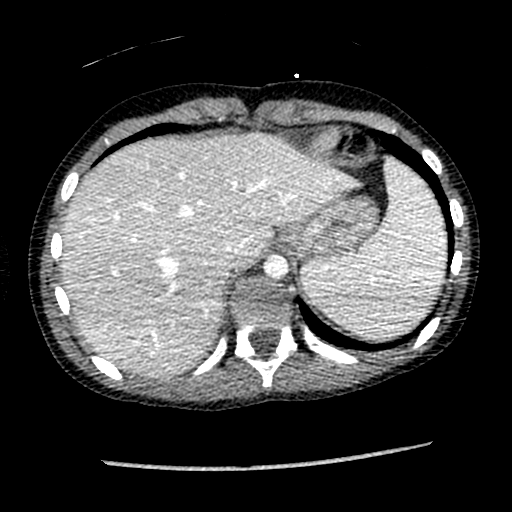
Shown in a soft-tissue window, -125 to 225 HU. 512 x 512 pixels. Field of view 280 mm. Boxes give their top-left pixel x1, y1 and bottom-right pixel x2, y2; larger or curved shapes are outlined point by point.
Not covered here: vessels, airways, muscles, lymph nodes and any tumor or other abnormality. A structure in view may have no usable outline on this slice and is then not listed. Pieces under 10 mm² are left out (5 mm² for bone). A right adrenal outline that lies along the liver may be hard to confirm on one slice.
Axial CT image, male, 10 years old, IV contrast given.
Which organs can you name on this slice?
Liver, right lung, spinal canal, stomach, spleen and left lung.
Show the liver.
Outline [256, 132, 271, 134, 306, 157, 339, 170, 360, 184, 307, 216, 276, 228, 264, 255, 229, 280, 217, 335, 210, 349, 196, 364, 165, 379, 148, 379, 128, 373, 97, 353, 86, 340, 64, 287, 63, 224, 75, 189, 102, 160, 141, 140, 156, 137, 208, 138].
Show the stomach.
Outline [358, 195, 368, 195, 374, 201, 379, 219, 375, 228, 356, 248, 344, 253, 320, 254, 303, 259, 289, 257, 278, 248, 277, 235, 281, 230, 306, 222, 333, 204].
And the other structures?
Right lung: x1=134 y1=124 x2=174 y2=138
Spinal canal: x1=250 y1=328 x2=279 y2=353
Spleen: outline [387, 154, 414, 170, 434, 193, 445, 224, 448, 259, 438, 297, 421, 323, 402, 336, 370, 341, 335, 323, 310, 301, 300, 282, 299, 267, 307, 259, 349, 254, 362, 246, 377, 229, 387, 206, 381, 164]
Left lung: outline [302, 305, 305, 305, 327, 327, 344, 337, 347, 337, 353, 341, 365, 345, 365, 347, 358, 348, 340, 345, 321, 337, 309, 326, 305, 320, 301, 309]; outline [383, 134, 397, 138, 412, 149, 418, 154, 434, 173, 447, 201, 447, 215, 445, 214, 431, 185, 413, 167, 396, 156, 390, 148, 383, 145]
Bones: x1=51 y1=233 x2=61 y2=258; x1=55 y1=286 x2=69 y2=313; x1=61 y1=173 x2=78 y2=199; outline [93, 357, 100, 357, 111, 363, 119, 372, 121, 377, 114, 379, 101, 371, 93, 362]; outline [222, 338, 225, 341, 225, 349, 219, 359, 205, 371, 199, 371, 198, 369, 214, 353]; x1=235 y1=328 x2=254 y2=359; outline [284, 328, 287, 328, 289, 330, 297, 346, 295, 349, 290, 350, 288, 354, 280, 361, 278, 366, 271, 375, 270, 385, 265, 386, 263, 385, 264, 381, 261, 373, 252, 364, 252, 362, 257, 360, 262, 362, 268, 362, 278, 357, 276, 354, 276, 349]; outline [306, 330, 308, 330, 322, 343, 341, 351, 349, 356, 352, 360, 346, 363, 339, 362, 320, 354, 313, 349, 306, 341]; x1=415 y1=318 x2=438 y2=346; x1=422 y1=149 x2=441 y2=173; x1=450 y1=199 x2=463 y2=226; x1=451 y1=251 x2=462 y2=274
Skin surface: x1=1 y1=245 x2=8 y2=278; outline [296, 79, 340, 82, 386, 98, 419, 123, 457, 167, 477, 216, 479, 266, 471, 304, 455, 338, 436, 356, 411, 371, 353, 393, 314, 401, 276, 401, 204, 412, 119, 401, 80, 384, 59, 365, 44, 340, 32, 307, 26, 271, 34, 217, 59, 163, 104, 112, 134, 95, 192, 82, 253, 86]